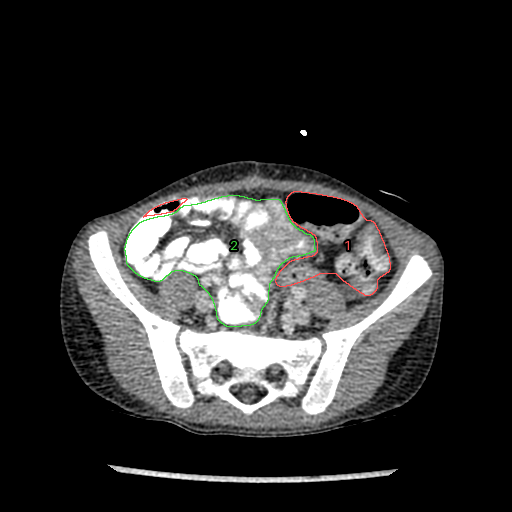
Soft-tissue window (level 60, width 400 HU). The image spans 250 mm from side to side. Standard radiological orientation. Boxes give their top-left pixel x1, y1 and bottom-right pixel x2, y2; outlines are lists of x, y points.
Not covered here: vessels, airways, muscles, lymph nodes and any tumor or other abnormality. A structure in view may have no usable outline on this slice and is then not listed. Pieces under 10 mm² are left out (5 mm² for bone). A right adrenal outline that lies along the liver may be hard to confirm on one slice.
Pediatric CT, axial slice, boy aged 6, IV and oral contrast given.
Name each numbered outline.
1: large intestine
2: small intestine
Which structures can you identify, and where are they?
Small intestine: outline [227, 195, 256, 200, 279, 199, 290, 221, 314, 239, 314, 251, 290, 257, 279, 266, 269, 284, 268, 300, 258, 320, 250, 325, 226, 326, 221, 323, 211, 297, 194, 275, 175, 270, 162, 280, 154, 281, 138, 275, 126, 263, 126, 239, 139, 222, 171, 214, 183, 205]
Large intestine: x1=143 y1=198 x2=187 y2=217; outline [293, 191, 347, 200, 356, 205, 367, 220, 375, 223, 389, 256, 390, 269, 377, 280, 377, 288, 372, 294, 364, 295, 335, 273, 320, 273, 286, 286, 276, 284, 276, 276, 289, 261, 311, 256, 317, 251, 315, 236, 293, 222, 288, 214, 285, 201]
Skeleton: outline [101, 231, 107, 236, 121, 278, 138, 302, 149, 312, 179, 326, 175, 344, 182, 359, 187, 385, 193, 396, 191, 404, 187, 407, 175, 405, 166, 395, 144, 325, 113, 294, 94, 266, 89, 250, 89, 239, 90, 236]; outline [187, 329, 196, 333, 239, 332, 285, 340, 317, 338, 321, 347, 317, 359, 294, 395, 280, 394, 250, 413, 245, 413, 215, 393, 199, 391, 199, 379, 194, 375, 190, 357, 180, 347, 179, 337] with a hole [224, 358, 238, 369, 234, 378, 218, 386, 211, 382, 208, 374, 210, 368] with a hole [276, 361, 289, 374, 281, 391, 262, 378, 261, 370] with a hole [238, 381, 262, 383, 268, 388, 268, 394, 256, 404, 243, 404, 228, 391, 228, 387]; outline [413, 255, 420, 256, 426, 262, 431, 275, 393, 309, 380, 316, 361, 332, 350, 348, 331, 401, 323, 411, 315, 414, 307, 413, 302, 407, 302, 400, 308, 392, 320, 360, 327, 349, 322, 335, 353, 326, 377, 309, 392, 292]
Outer skin contour: outline [240, 160, 291, 164, 330, 176, 388, 208, 435, 243, 443, 262, 439, 336, 427, 376, 408, 401, 372, 419, 309, 435, 204, 435, 127, 413, 97, 395, 82, 380, 66, 350, 60, 324, 62, 274, 76, 235, 95, 218, 129, 206, 189, 174]